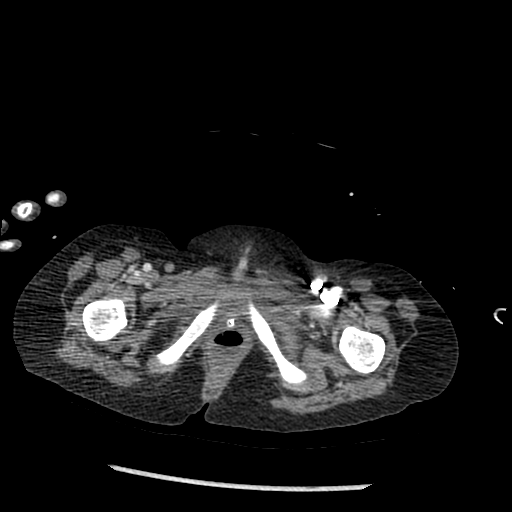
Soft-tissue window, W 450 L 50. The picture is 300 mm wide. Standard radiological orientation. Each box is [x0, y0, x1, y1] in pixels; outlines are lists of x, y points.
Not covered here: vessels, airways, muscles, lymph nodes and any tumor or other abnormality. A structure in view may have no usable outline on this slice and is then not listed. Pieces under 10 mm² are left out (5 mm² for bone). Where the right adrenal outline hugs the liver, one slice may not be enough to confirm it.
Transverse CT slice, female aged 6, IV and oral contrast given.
Outlined structures:
Upper right femur: [83, 299, 127, 340]
Rectum: [209, 328, 251, 368]
Upper left femur: [338, 326, 385, 372]
Remaining bones: outline 213,305 215,305 215,310 213,312 214,314 204,330 182,352 181,355 174,362 168,364 161,363 158,358 158,354 174,344 183,335 200,312; outline 250,305 257,311 269,326 281,354 290,363 305,374 305,378 303,380 298,383 290,383 282,377 273,355 259,338 253,326 251,314 249,313
Body surface (skin): outline 106,224 151,228 180,245 219,226 261,226 284,234 317,260 363,260 400,268 410,274 447,315 457,339 455,370 449,382 428,399 363,423 314,431 277,433 244,429 219,425 200,415 176,425 153,425 111,411 33,373 24,362 14,336 16,305 34,275 69,242